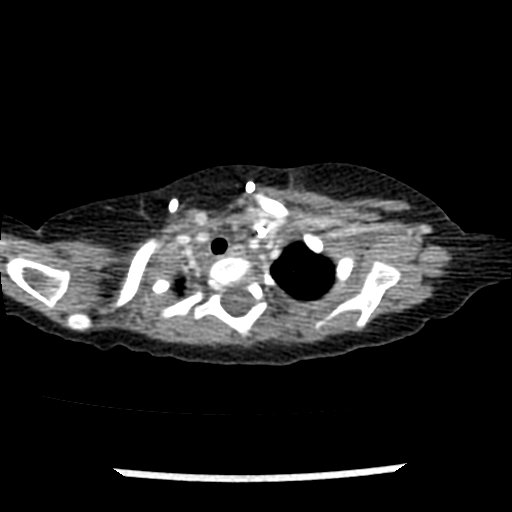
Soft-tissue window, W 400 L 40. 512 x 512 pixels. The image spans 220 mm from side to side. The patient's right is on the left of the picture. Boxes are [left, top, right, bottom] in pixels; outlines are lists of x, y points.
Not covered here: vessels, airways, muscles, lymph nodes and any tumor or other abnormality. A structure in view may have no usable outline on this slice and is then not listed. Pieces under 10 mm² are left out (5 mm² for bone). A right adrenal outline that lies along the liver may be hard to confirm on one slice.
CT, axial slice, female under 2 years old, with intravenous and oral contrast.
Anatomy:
Spinal canal: [221, 286, 251, 317]
Left lung: [272, 243, 333, 298]
Esophagus: [229, 245, 244, 255]
Bones: outline 16,258 29,260 68,273 67,287 51,307 19,286 12,279 8,273 7,265; [67, 314, 89, 329]; outline 151,241 153,241 156,244 156,246 145,264 135,293 126,302 118,305 117,303 120,298 121,291 126,282 132,260 136,253 145,244; [154, 281, 167, 291]; [163, 292, 201, 316]; outline 214,295 219,296 219,303 221,307 230,316 235,318 245,316 254,306 260,303 265,303 266,306 253,321 249,328 245,332 241,332 213,314 207,313 200,317 195,317 196,308 206,303; [209, 257, 248, 288]; [250, 284, 261, 296]; [261, 199, 285, 215]; [265, 275, 272, 283]; [306, 236, 321, 251]; outline 375,262 379,262 394,268 399,273 399,277 393,285 385,289 378,304 366,321 362,325 357,324 362,314 362,311 358,308 345,309 329,316 340,305 361,293 366,279; [338, 260, 351, 276]
Skin surface: outline 326,163 360,166 388,176 430,200 442,216 462,232 495,238 500,244 501,256 492,279 467,293 456,305 425,317 416,328 402,335 286,361 211,361 180,355 158,356 123,345 100,349 44,331 10,314 6,308 0,282 0,251 6,218 14,218 36,230 53,216 67,210 161,188 207,168 234,164 299,168